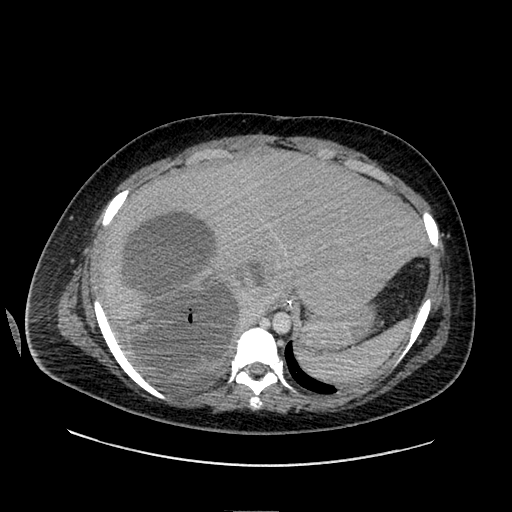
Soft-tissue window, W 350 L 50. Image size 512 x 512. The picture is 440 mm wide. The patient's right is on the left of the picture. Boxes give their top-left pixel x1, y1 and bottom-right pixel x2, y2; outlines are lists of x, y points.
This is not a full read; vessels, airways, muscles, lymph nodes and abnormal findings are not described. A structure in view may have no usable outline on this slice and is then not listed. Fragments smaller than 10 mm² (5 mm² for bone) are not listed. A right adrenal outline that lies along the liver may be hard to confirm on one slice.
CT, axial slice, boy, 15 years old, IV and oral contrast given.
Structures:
- Spinal canal: x1=248 y1=362 x2=265 y2=375
- Esophagus: x1=283 y1=294 x2=299 y2=310
- Liver: outline [280, 150, 299, 152, 337, 166, 403, 206, 422, 225, 429, 242, 429, 257, 417, 256, 408, 260, 369, 300, 342, 315, 317, 315, 305, 307, 294, 289, 290, 289, 237, 334, 231, 356, 207, 388, 193, 393, 171, 393, 157, 388, 137, 370, 121, 348, 102, 304, 98, 260, 108, 226, 133, 193, 158, 178, 189, 168, 223, 166, 256, 154]
- Spleen: outline [408, 316, 412, 317, 411, 321, 396, 349, 379, 367, 358, 379, 335, 382, 317, 377, 304, 368, 298, 357, 298, 346, 313, 353, 336, 352, 364, 342]
- Stomach: x1=301 y1=304 x2=375 y2=350
- Bones: outline [96, 302, 100, 305, 115, 340, 125, 358, 141, 378, 162, 397, 154, 395, 143, 388, 130, 377, 119, 364, 110, 350, 99, 326, 94, 305]; outline [126, 190, 127, 194, 123, 203, 110, 221, 107, 224, 104, 224, 103, 217, 111, 201, 118, 194]; outline [253, 328, 261, 328, 273, 338, 277, 357, 282, 363, 281, 375, 289, 387, 284, 385, 278, 377, 276, 381, 266, 386, 256, 395, 249, 386, 238, 383, 235, 376, 230, 380, 232, 376, 232, 362, 237, 353, 238, 340, 244, 332] with a hole [253, 361, 261, 361, 269, 364, 278, 376, 276, 377, 269, 372, 262, 380, 254, 381, 245, 372, 240, 372, 237, 375, 235, 374, 239, 367]; x1=250 y1=397 x2=258 y2=406; outline [427, 300, 429, 300, 430, 303, 427, 317, 416, 338, 404, 353, 410, 341, 411, 331, 417, 316, 422, 306]; x1=424 y1=213 x2=437 y2=244
- Skin surface: outline [225, 112, 330, 116, 362, 122, 401, 138, 433, 166, 459, 213, 475, 282, 475, 325, 471, 348, 460, 374, 445, 390, 410, 409, 354, 427, 298, 435, 229, 435, 167, 425, 128, 413, 52, 379, 38, 367, 20, 341, 16, 328, 24, 315, 38, 259, 74, 195, 101, 164, 141, 134, 175, 120]